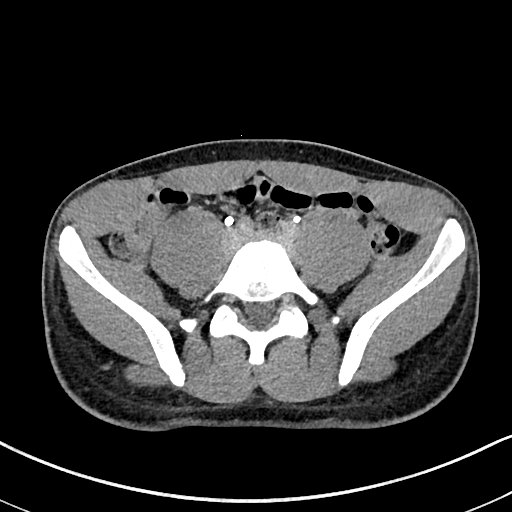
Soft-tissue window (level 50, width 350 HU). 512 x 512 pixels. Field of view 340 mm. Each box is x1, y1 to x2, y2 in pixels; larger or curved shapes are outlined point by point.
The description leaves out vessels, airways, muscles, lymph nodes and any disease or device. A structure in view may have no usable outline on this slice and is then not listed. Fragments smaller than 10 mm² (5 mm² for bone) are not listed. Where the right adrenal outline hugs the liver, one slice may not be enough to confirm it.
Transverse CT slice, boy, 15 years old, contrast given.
On this slice:
Small intestine at outline [257, 175, 262, 175, 282, 186, 305, 194, 348, 191, 352, 195, 353, 204, 351, 208, 341, 210, 326, 209, 318, 205, 307, 209, 292, 210, 268, 200, 256, 200, 251, 207, 246, 207, 219, 199, 219, 195, 222, 192, 247, 184]. Large intestine at outline [161, 186, 184, 188, 189, 192, 190, 200, 188, 203, 175, 205, 166, 214, 153, 234, 147, 266, 140, 268, 125, 257, 112, 252, 108, 246, 108, 241, 114, 230, 135, 226, 140, 215, 140, 199, 147, 192]; outline [263, 211, 273, 212, 278, 214, 280, 217, 276, 227, 271, 231, 262, 231, 257, 226, 257, 217]; outline [357, 193, 367, 196, 378, 208, 383, 217, 388, 222, 395, 224, 399, 228, 401, 236, 400, 243, 391, 254, 385, 257, 376, 258, 371, 254, 366, 236, 368, 219, 356, 205, 355, 195]. Bones at outline [67, 226, 74, 229, 90, 261, 99, 273, 120, 293, 150, 313, 168, 331, 184, 374, 182, 385, 174, 384, 161, 368, 151, 342, 140, 324, 88, 283, 60, 255, 59, 239]; x1=180 y1=319 x2=196 y2=331; outline [262, 240, 281, 245, 297, 276, 315, 295, 316, 301, 309, 303, 299, 294, 291, 291, 265, 301, 243, 300, 232, 293, 216, 292, 207, 301, 206, 298, 221, 281, 236, 252, 249, 242]; outline [222, 305, 226, 305, 237, 316, 237, 321, 251, 332, 267, 331, 278, 323, 282, 311, 291, 311, 292, 308, 296, 307, 306, 319, 307, 330, 301, 337, 282, 335, 272, 339, 264, 348, 263, 361, 259, 364, 253, 364, 249, 361, 251, 352, 250, 345, 246, 340, 234, 334, 215, 337, 210, 332, 212, 318, 216, 310]; outline [449, 219, 454, 219, 459, 224, 464, 235, 464, 248, 436, 277, 395, 307, 376, 326, 351, 379, 342, 385, 339, 382, 340, 368, 356, 322, 366, 312, 403, 287, 420, 270]. The skin surface is at outline [240, 138, 303, 140, 342, 148, 428, 178, 446, 188, 463, 205, 473, 224, 479, 251, 477, 326, 461, 376, 451, 391, 431, 409, 401, 423, 370, 429, 185, 427, 140, 431, 113, 425, 91, 415, 64, 391, 48, 357, 40, 291, 46, 233, 60, 203, 83, 183, 118, 166, 183, 146].